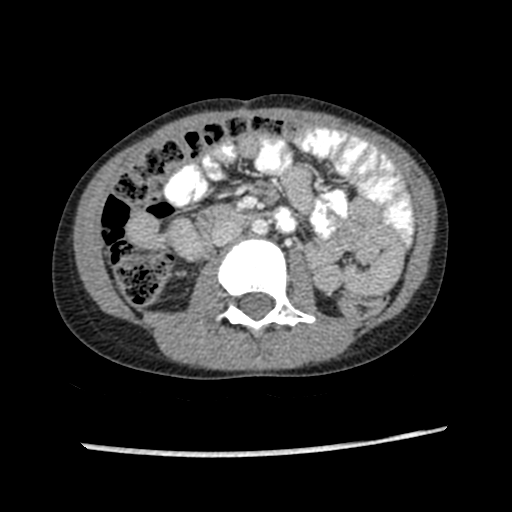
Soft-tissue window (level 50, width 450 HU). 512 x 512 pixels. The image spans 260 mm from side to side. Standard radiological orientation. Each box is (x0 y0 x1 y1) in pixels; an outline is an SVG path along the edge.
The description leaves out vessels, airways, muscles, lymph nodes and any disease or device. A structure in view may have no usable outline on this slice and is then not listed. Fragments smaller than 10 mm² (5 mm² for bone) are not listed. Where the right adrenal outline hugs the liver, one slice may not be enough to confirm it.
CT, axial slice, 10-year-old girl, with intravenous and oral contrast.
Outlined structures:
Duodenum: outline M214 204H227L240 213L258 212L260 213V215L246 225H240L232 220L227 219L219 220L214 223L210 229L213 247L212 250L209 252L207 251L197 228L196 217L202 209Z; area 3.1 cm². The small bowel is at outline M135 212H143L154 218L158 222V233H163L175 218L183 217L191 220L207 253V257L200 260H186L171 245L151 249L135 245L128 237L127 232L128 224Z; outline M289 120L314 127L334 128L357 136L388 156L403 176L413 207L414 235L410 248L404 254L399 278L387 292L364 295L349 291L342 284L329 293L320 290L305 256L307 245L316 236L309 219L291 204L279 179L256 168L248 157H239L224 166L225 177L210 180L211 192L198 201L180 207L164 195L167 179L182 166L198 160L226 141L247 134L281 136Z; (268 206 297 233); area 62.0 cm². Large bowel: outline M241 115L282 118L281 132L256 131L224 139L196 159L177 167L161 188V197L175 209L168 219L160 221L139 209L130 215L125 227L127 239L140 251L168 250L174 255V267L163 291L152 304L144 307L129 304L118 289L100 236V213L108 191L117 178L151 147L195 126Z; (336 295 389 320); area 29.0 cm². The bone is at outline M251 239L271 242L282 253L286 275L285 295L296 310L312 316L314 318L312 322L299 321L293 325L270 322L253 327L232 323L224 314L233 306L258 322L276 305L275 298L264 291H247L233 295L218 280V269L226 255L240 242Z. Body surface (skin): outline M268 94L307 96L352 110L401 137L428 163L445 200L448 242L441 285L425 319L408 338L380 357L351 369L314 376L188 379L133 369L89 348L76 337L60 315L52 286L56 232L64 207L80 178L122 138L174 108L206 99L251 98Z.